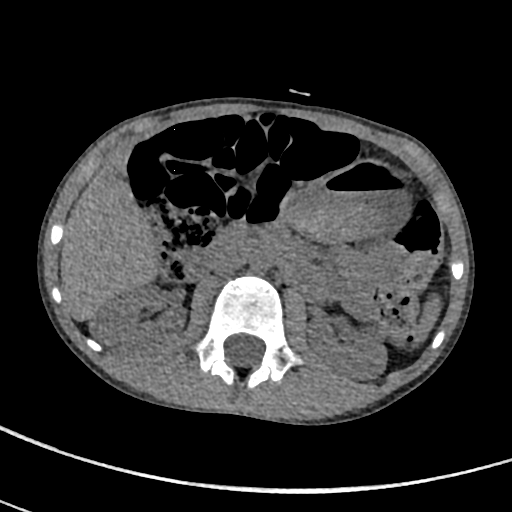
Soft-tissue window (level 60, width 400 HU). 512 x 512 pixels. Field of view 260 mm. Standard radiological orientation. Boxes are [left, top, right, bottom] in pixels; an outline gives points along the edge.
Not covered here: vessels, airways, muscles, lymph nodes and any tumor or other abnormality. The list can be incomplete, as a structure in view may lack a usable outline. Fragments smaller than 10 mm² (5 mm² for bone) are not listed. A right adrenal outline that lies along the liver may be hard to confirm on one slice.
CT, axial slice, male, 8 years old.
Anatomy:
Liver at outline 121,144 127,145 122,172 145,233 154,278 100,300 86,320 80,322 69,313 60,284 60,257 66,222 86,187. Right kidney: outline 148,285 165,289 186,308 185,323 181,331 170,339 131,347 111,349 97,342 89,330 89,323 96,309 112,298. The small intestine is at outline 246,111 280,112 314,120 331,130 353,132 361,139 361,155 302,187 282,169 277,159 268,158 252,181 240,181 226,192 223,219 209,205 179,207 162,192 135,199 124,172 126,154 132,142 181,120; outline 280,219 297,237 322,247 354,245 383,234 389,235 398,262 371,294 378,311 378,333 382,341 363,329 339,302 321,305 309,301 268,265 243,266 223,276 207,274 194,283 198,257 231,221 247,226 264,226. Large intestine at outline 160,194 179,209 206,206 216,214 223,225 210,244 197,256 189,286 164,285 158,280 154,255 138,203; outline 269,160 275,160 282,172 293,181 278,218 270,223 257,225 230,218 226,213 228,192 240,183 252,184 264,164; outline 420,194 426,194 435,204 445,231 445,250 440,269 419,299 414,329 417,349 403,351 392,347 381,335 380,315 373,295 378,285 400,262 390,235. Spinal canal at outline 237,333 253,334 262,341 264,347 263,355 256,364 251,366 239,366 227,359 224,351 225,342 228,337. Stomach: outline 370,157 403,169 413,180 411,202 390,228 364,241 323,245 308,241 288,225 284,216 286,207 300,191. The left kidney is at outline 332,313 347,316 354,327 373,337 385,347 386,364 381,374 369,380 355,380 334,370 315,353 307,335 308,322 315,317 325,317. Spleen at outline 431,292 439,293 442,296 442,310 427,337 423,343 420,344 417,335 418,321 424,301 428,294. Skeleton: [51, 226, 62, 243]; [52, 288, 60, 301]; [87, 340, 100, 350]; outline 247,276 264,280 276,291 286,345 300,361 294,361 280,379 275,381 269,375 253,387 248,382 261,366 266,350 266,344 260,337 239,331 223,341 223,361 233,373 231,383 212,374 210,368 204,371 197,349 208,333 217,299 224,287 230,281; [432, 332, 443, 347]; [452, 263, 462, 278]. Outer skin contour: outline 212,98 299,103 373,120 416,138 434,155 447,174 463,208 473,248 474,277 469,310 459,337 440,366 420,385 383,409 342,423 295,425 156,405 128,395 101,379 71,351 52,324 38,284 38,238 48,204 66,172 92,142 116,124 154,109.